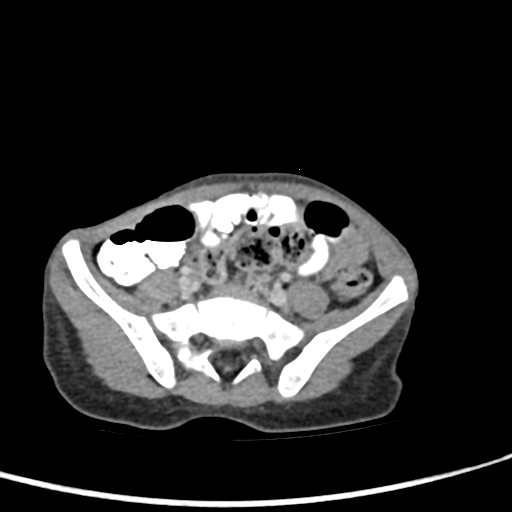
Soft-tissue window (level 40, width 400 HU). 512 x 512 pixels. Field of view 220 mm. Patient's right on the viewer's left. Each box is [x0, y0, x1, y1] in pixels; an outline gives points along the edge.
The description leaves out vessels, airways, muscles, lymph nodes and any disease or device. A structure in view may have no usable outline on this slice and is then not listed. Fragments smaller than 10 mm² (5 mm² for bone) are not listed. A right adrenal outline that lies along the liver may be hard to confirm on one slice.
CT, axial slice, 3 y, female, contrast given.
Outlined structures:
[{"structure": "large intestine", "location": ["outline 168,203 186,206 197,219 196,233 187,244 179,264 153,271 131,285 121,284 107,276 97,260 97,252 107,237 151,209", "outline 285,224 298,227 307,240 308,251 301,262 286,264 277,261 264,269 243,270 228,259 226,276 222,282 211,284 202,277 201,254 205,249 224,247 238,230 246,226", "outline 342,266 359,266 370,272 372,275 372,280 369,287 363,293 349,298 336,295 330,288 329,280 334,269"]},
{"structure": "small intestine", "location": ["outline 253,191 285,194 299,205 312,199 324,199 343,207 367,241 369,254 366,261 336,265 324,282 319,282 314,275 299,276 296,269 308,256 310,241 306,232 291,222 242,222 234,228 224,245 190,250 199,232 199,220 190,203 215,200 232,192"]},
{"structure": "skeleton", "location": ["outline 70,240 76,240 79,244 79,250 89,272 104,292 121,308 146,319 158,342 171,359 174,379 174,384 171,387 166,387 151,374 120,325 77,284 62,251 63,246", "outline 217,297 230,297 261,306 295,326 302,332 302,336 278,358 273,359 266,343 259,336 243,340 218,339 199,331 190,335 187,343 183,344 160,330 152,318 155,314 170,312 186,304 192,304 197,309 199,302", "outline 184,346 187,347 192,356 198,356 204,352 209,351 207,360 217,374 218,379 214,379 202,370 198,370 193,367 188,367 178,357 180,349", "[234, 359, 260, 382]", "outline 395,276 402,279 406,287 407,298 350,331 328,350 306,381 293,395 282,395 278,389 278,384 284,367 293,361 319,333 342,326 364,312"]},
{"structure": "outer skin contour", "location": ["outline 234,172 283,172 315,180 374,216 409,253 417,273 417,298 401,353 399,397 385,415 364,423 295,433 260,432 221,419 203,419 167,430 146,430 89,417 70,405 55,386 43,355 42,294 46,265 56,244 73,230 150,205 188,181 210,174"]}]